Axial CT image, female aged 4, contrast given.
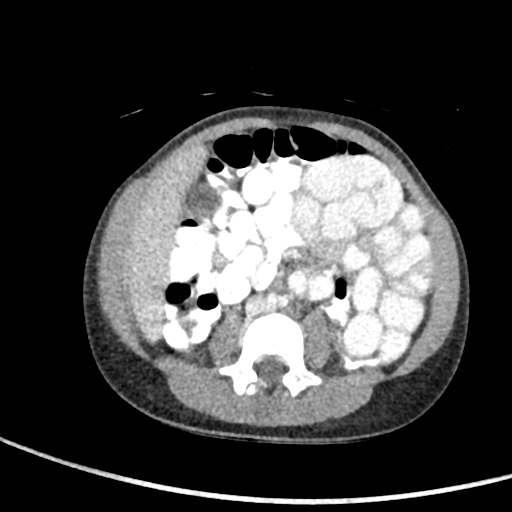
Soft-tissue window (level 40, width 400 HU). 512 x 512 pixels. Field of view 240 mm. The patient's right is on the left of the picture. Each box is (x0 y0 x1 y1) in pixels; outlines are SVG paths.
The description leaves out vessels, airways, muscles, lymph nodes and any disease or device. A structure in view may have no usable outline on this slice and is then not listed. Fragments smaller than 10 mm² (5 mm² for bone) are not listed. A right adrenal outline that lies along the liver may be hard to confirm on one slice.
Structures:
Liver: outline M202 145L207 147V154L179 204L169 272L161 291V336L156 343L150 344L136 326L124 294L121 266L128 225L140 196L152 179L179 155Z
Gallbladder: outline M197 183L209 184L215 188L221 196V201L218 209L214 214L210 216L201 215L193 212L190 210L185 202V196L188 188L191 185Z
Small intestine: outline M351 156L373 157L396 176L404 197L418 208L425 219L424 231L433 253L434 273L424 299L423 317L405 352L393 361L384 365L378 356L354 357L346 352L343 333L354 313L350 277L340 264L310 255L300 246L283 249L269 285L263 290H252L236 303L223 302L215 290L199 291L197 271L186 280L171 275L176 233L183 217L207 220L222 232L228 227L235 210L252 212L256 208L242 193V181L249 173L294 163L316 165L333 158Z; outline M297 269L312 270L319 274L328 276L331 282L330 293L325 297L312 301H307L295 296L288 287L287 278L293 271Z
Large intestine: outline M194 274L197 275L196 291L198 293L213 291L217 294L221 315L203 340L187 349L180 350L171 346L164 336L163 294L166 284L170 280L185 282Z; outline M292 123L312 125L338 138L355 140L372 152L338 155L316 163L296 161L252 169L230 184L246 201L247 209L234 208L227 225L223 229L216 227L213 219L224 197L209 182L204 170L211 142L221 134Z; outline M322 262L337 265L345 273L348 280L351 314L341 334L343 351L352 359L367 357L378 358V365L349 370L343 367L342 360L334 348L333 330L330 320L327 314L316 305L320 300L327 298L333 288L332 278L312 267V265Z
Bones: outline M273 312L283 314L300 327L303 336V364L321 381L318 384L307 385L293 396L282 381L290 367L277 354H263L252 363V369L257 377L251 383L255 391L251 394L246 392L239 394L234 389L232 377L219 370L234 364L239 359L242 352L241 341L247 326L254 320Z
Skin surface: outline M255 104L334 112L358 118L378 128L411 159L457 228L469 277V315L461 357L438 399L420 416L393 433L339 444L263 443L190 433L159 423L126 402L108 384L94 360L84 323L82 279L90 239L108 200L127 176L185 128L218 112Z